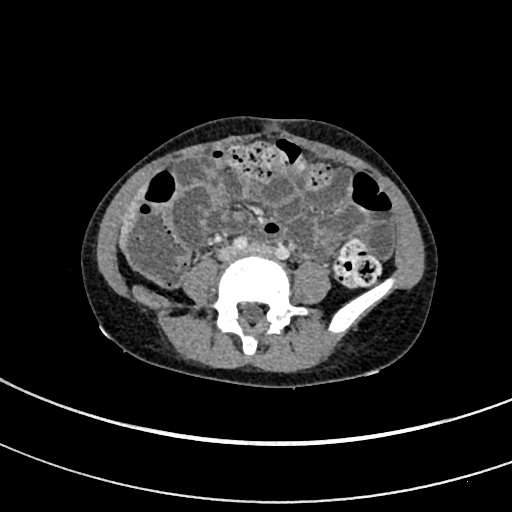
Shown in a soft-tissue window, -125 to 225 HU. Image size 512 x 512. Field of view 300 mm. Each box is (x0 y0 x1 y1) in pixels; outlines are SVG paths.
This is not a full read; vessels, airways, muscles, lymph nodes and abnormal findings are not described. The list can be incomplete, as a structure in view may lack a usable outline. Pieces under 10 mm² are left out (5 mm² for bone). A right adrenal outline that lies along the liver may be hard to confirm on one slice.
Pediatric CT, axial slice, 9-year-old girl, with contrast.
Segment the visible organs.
- Liver: outline M144 183L145 186L135 208L132 219L127 231L119 243V231L124 212L132 197Z
- Large intestine: outline M163 169L170 170L176 182L168 208L171 230L191 252V260L183 280L174 289L164 288L136 272L127 262L123 250L124 240L148 183L155 173Z; outline M279 137L288 138L299 145L304 150L307 160L329 163L333 167L330 181L321 187L308 189L307 181L303 177L288 170L278 172L267 181H257L246 177L235 167L220 164L211 153V150L215 148Z; outline M348 240H361L380 261L382 265L381 274L375 283L368 286L346 287L335 278L333 274L334 260L343 244Z
- Small intestine: outline M195 152H205L218 167L235 170L246 180L258 184H268L283 173L294 175L303 180L306 192L327 188L339 166L372 175L393 203L395 249L392 256L382 259L360 237L344 239L326 262L299 258L293 242H269L243 234L212 233L206 237L202 248L190 247L177 235L171 221L179 185L173 163L177 157Z
- Bones: outline M249 257H258L277 264L287 278L288 302L293 307L303 308L306 311L292 314L289 322L279 333H269L271 322L267 318V313L270 306L261 301H239L236 304L237 324L244 336H250L256 342L255 350L251 354L245 353L242 338L237 333L223 331L218 326L219 312L215 307L219 297L220 281L226 270L236 261Z; outline M388 280L392 281L391 285L385 293L365 308L345 329L341 331H333L329 328L334 316L343 307Z
- Skin surface: outline M233 116L317 120L347 130L384 159L419 205L433 234L437 252L431 303L416 340L404 354L380 371L344 381L287 389L250 387L187 375L147 363L120 348L100 328L86 295L80 268L84 235L96 207L126 171L164 142L194 126Z